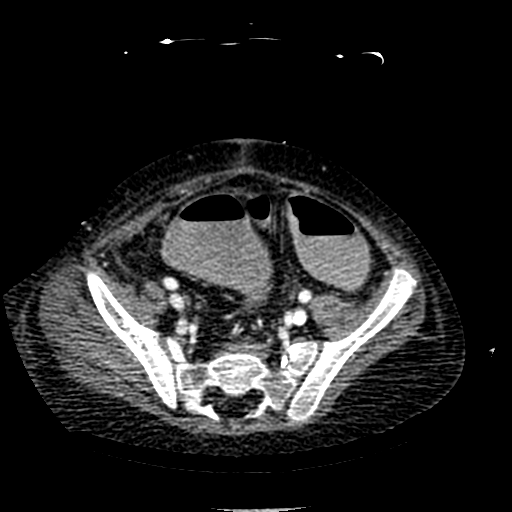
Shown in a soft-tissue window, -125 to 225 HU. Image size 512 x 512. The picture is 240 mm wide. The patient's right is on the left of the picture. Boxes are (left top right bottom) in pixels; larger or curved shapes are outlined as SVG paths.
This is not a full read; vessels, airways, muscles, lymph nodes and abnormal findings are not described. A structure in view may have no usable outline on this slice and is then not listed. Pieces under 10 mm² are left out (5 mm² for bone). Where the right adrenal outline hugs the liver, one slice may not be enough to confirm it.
Pediatric CT, axial slice, male, 4 years old, IV contrast given.
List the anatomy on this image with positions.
Large intestine at outline M213 193H228L239 199L269 253L270 277L253 290L229 289L209 283L169 265L162 258V239L175 214L189 201Z; (247 193 272 227); outline M290 192L310 194L325 201L346 215L360 230L369 246L370 269L359 287L351 291L341 290L318 281L304 270L294 247L285 212V198Z. Rectum at (244 289 267 310). The skeleton is at outline M90 274L103 282L139 324L155 332L157 344L171 365L175 387L176 367L181 362L172 356L168 340L178 345L182 362L192 365L206 364L227 354L263 351L267 354L263 365L273 370L283 368L306 342H314L318 346L317 353L309 369L301 375V381L288 391L289 400L280 409L267 405L257 414L266 397L261 388L250 387L231 393L217 384L203 389L198 404L209 406L216 418L188 408L180 399H176L172 406L163 400L140 361L99 312L88 285Z; outline M396 270H404L415 281L401 307L383 327L361 344L342 364L313 411L301 421L293 418L288 413L290 404L320 358L324 344L346 338L368 319L384 297Z. The outer skin contour is at outline M226 138L283 142L332 160L381 198L417 236L449 288L464 334L461 372L437 403L391 429L355 441L309 451L248 457L196 455L127 445L76 430L53 411L32 379L18 349L5 307L8 292L48 259L129 175L174 151Z.